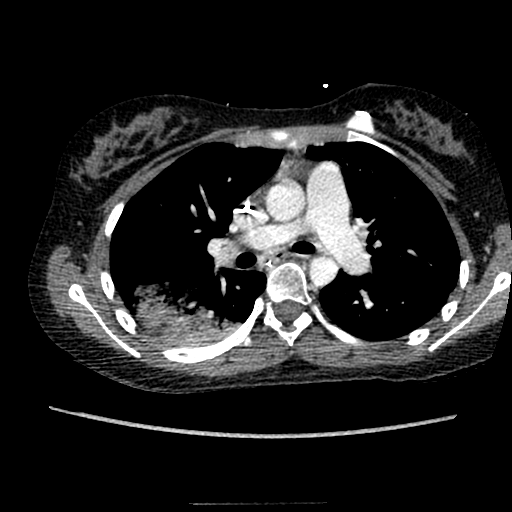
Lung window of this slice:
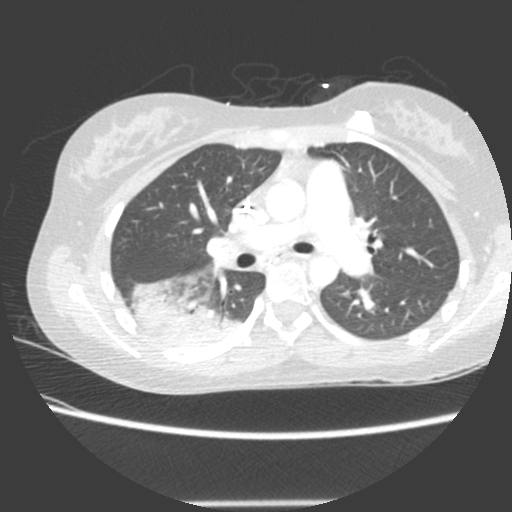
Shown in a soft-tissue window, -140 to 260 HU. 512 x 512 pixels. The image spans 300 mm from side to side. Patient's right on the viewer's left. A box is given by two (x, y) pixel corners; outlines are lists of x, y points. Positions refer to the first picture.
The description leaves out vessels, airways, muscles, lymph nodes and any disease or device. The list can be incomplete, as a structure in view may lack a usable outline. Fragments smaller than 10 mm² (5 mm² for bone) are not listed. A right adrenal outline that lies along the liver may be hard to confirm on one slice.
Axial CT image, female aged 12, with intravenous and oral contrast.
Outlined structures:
The vertebral canal is at outline (284, 300) (292, 301) (300, 307) (299, 315) (290, 322) (282, 321) (277, 316) (275, 311) (276, 305). The right lung is at outline (205, 144) (229, 144) (242, 150) (263, 148) (281, 154) (273, 172) (231, 210) (227, 229) (221, 235) (211, 237) (205, 245) (211, 257) (209, 268) (219, 281) (222, 298) (228, 291) (225, 270) (260, 272) (265, 277) (265, 286) (243, 320) (231, 319) (210, 307) (207, 304) (208, 293) (195, 297) (197, 275) (137, 283) (129, 304) (112, 277) (112, 235) (126, 205) (178, 159) with a hole (199, 181) (216, 212) (218, 221) (215, 224) (205, 212) (197, 189) with a hole (191, 203) (198, 210) (197, 218) (189, 212); (178, 283)-(184, 291); (237, 254)-(254, 267); area 56.1 cm². Left lung: (294, 242)-(312, 253); outline (334, 142) (363, 142) (398, 160) (435, 199) (457, 247) (457, 278) (445, 300) (426, 321) (395, 337) (367, 339) (355, 335) (339, 325) (320, 301) (321, 291) (340, 272) (353, 278) (371, 276) (374, 268) (368, 249) (376, 250) (382, 246) (379, 235) (373, 241) (369, 240) (371, 235) (377, 235) (377, 230) (371, 228) (376, 218) (365, 220) (354, 212) (344, 166) (335, 159) (315, 158) (308, 154) (312, 146) (323, 147) with a hole (407, 247) (412, 247) (421, 257) (407, 254) with a hole (360, 287) (369, 290) (375, 304) (371, 311) (361, 303) (349, 305) (359, 297) (357, 290); area 57.3 cm². Esophagus at (265, 251)-(287, 268). Right breast at outline (156, 94) (190, 96) (220, 104) (225, 108) (223, 120) (215, 128) (151, 158) (93, 208) (75, 209) (66, 204) (57, 193) (57, 175) (64, 151) (75, 134) (90, 119) (111, 106); area 35.8 cm². Left breast: outline (372, 83) (432, 95) (468, 118) (483, 138) (495, 166) (501, 184) (499, 203) (489, 207) (476, 205) (449, 177) (411, 147) (381, 132) (347, 125) (332, 115) (329, 110) (332, 102) (350, 90); area 32.8 cm². The bone is at outline (73, 284) (77, 284) (81, 287) (86, 300) (96, 311) (96, 313) (100, 317) (105, 326) (119, 340) (121, 340) (130, 348) (138, 352) (138, 357) (123, 348) (107, 333) (91, 311) (83, 304) (73, 300) (70, 297) (68, 290); (101, 272)-(113, 298); (105, 204)-(122, 235); (116, 309)-(134, 333); outline (258, 298) (260, 298) (263, 302) (263, 306) (261, 311) (256, 316) (253, 325) (246, 336) (249, 339) (247, 344) (245, 344) (244, 340) (210, 359) (191, 363) (170, 360) (165, 355) (164, 352) (169, 349) (180, 347) (203, 347) (212, 345) (225, 339) (247, 320) (252, 313) (255, 302); outline (269, 302) (269, 306) (275, 318) (281, 323) (279, 329) (283, 332) (289, 333) (295, 330) (296, 327) (293, 323) (304, 312) (311, 318) (311, 321) (293, 340) (292, 345) (289, 345) (276, 329) (264, 322) (264, 318) (267, 311) (266, 305); outline (286, 263) (295, 264) (301, 268) (306, 283) (305, 292) (311, 299) (310, 301) (303, 303) (294, 299) (285, 298) (276, 302) (269, 295) (267, 287) (270, 272) (273, 269); (274, 132)-(286, 139); (313, 306)-(323, 321); (328, 326)-(354, 342); outline (350, 131) (371, 138) (378, 143) (388, 147) (392, 152) (367, 141) (349, 141) (348, 133); (408, 329)-(428, 345); outline (500, 272) (507, 272) (509, 274) (508, 286) (501, 291) (496, 292) (489, 298) (469, 321) (456, 332) (448, 336) (432, 350) (428, 349) (431, 345) (470, 316) (478, 308) (480, 304) (489, 295) (493, 287) (494, 280); (442, 301)-(456, 321); (460, 261)-(468, 287). The body surface (skin) is at outline (377, 82) (416, 88) (458, 108) (479, 132) (500, 177) (503, 197) (510, 211) (510, 302) (503, 314) (495, 344) (482, 363) (417, 383) (355, 380) (299, 387) (160, 393) (125, 385) (89, 369) (44, 332) (28, 294) (30, 262) (50, 206) (64, 149) (93, 116) (119, 102) (152, 94) (182, 94) (246, 108) (301, 108).